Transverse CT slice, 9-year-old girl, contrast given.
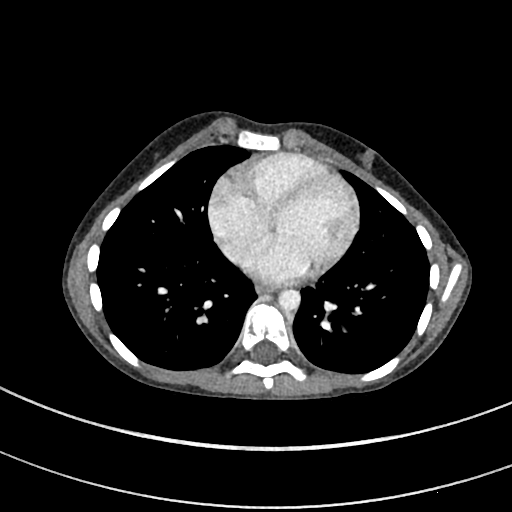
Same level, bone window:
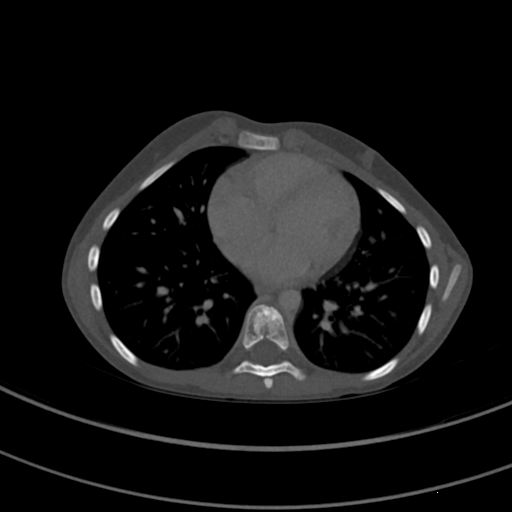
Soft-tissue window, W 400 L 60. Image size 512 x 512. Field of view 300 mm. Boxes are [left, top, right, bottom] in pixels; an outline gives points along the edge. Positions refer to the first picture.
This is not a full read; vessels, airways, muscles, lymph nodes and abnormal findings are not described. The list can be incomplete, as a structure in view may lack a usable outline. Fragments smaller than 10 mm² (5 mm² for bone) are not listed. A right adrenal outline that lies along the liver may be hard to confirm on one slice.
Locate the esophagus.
At [258, 286, 279, 295].
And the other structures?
Vertebral canal: outline 263,340 270,341 278,347 278,358 273,363 262,364 255,361 252,357 253,346 256,343
Right lung: outline 209,146 233,146 247,153 216,179 207,200 206,214 213,242 250,281 255,298 245,312 237,338 222,359 205,367 169,369 138,357 110,327 98,284 100,248 122,210 136,195 185,156 with a hole 160,285 168,289 167,294 157,293 with a hole 206,299 213,304 205,312 200,306 with a hole 204,312 209,321 199,326 195,318; area 78.6 cm²
Left lung: outline 345,173 370,186 407,220 417,233 429,263 425,303 411,337 389,360 361,373 334,371 312,363 300,349 293,330 302,303 301,291 314,287 343,259 360,229 360,203 with a hole 325,300 338,306 327,316 323,309 with a hole 325,317 331,323 329,331 319,324; area 53.8 cm²
Heart: outline 274,150 301,152 332,166 353,189 359,206 357,232 343,254 321,275 294,287 253,281 220,249 208,218 208,202 220,176 255,154; area 54.9 cm²
Left nipple area: outline 366,148 373,150 375,153 372,165 369,170 366,170 361,167 355,160 356,154 358,152 364,151; area 1.1 cm²
Bone: [87, 245, 99, 271]; [90, 283, 101, 310]; [102, 208, 119, 230]; outline 110,335 115,336 134,355 137,359 137,365 130,363 119,354 110,340; outline 170,162 173,163 167,169 149,184 139,189 140,184 149,175 158,168; outline 245,360 263,366 268,366 271,364 277,364 283,361 287,361 299,369 305,377 302,380 299,380 286,371 280,372 270,377 273,380 272,386 267,388 263,383 264,378 261,376 257,376 249,372 233,372 233,370; outline 243,132 249,132 252,134 258,134 262,136 275,137 278,140 278,147 276,149 263,150 244,147 240,145 238,142 240,135; outline 258,304 272,306 281,314 289,343 285,350 282,350 273,341 267,338 261,339 248,349 244,347 242,340 247,315 249,311; outline 395,358 398,359 398,362 390,372 373,380 362,379 366,374 381,367; outline 377,188 381,188 393,196 405,208 406,212 403,213 392,205 378,191; [416, 225, 431, 248]; [418, 304, 431, 334]; [430, 264, 439, 288]; [442, 264, 461, 300]
Body surface (skin): outline 213,111 230,112 265,123 322,124 343,132 384,158 444,220 467,255 471,284 451,329 419,366 372,393 323,401 263,403 189,397 153,389 118,369 91,344 68,308 62,285 66,253 78,225 112,180 158,135 185,118